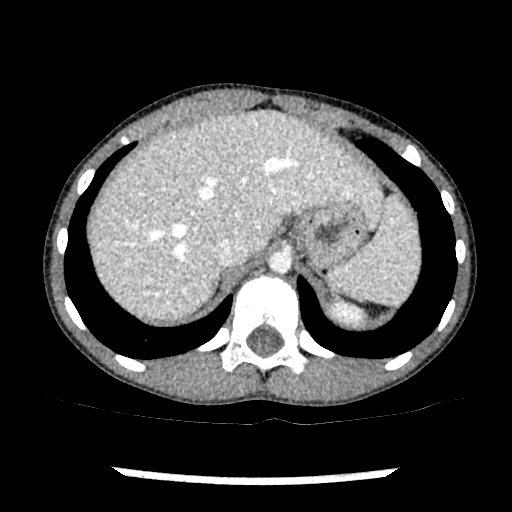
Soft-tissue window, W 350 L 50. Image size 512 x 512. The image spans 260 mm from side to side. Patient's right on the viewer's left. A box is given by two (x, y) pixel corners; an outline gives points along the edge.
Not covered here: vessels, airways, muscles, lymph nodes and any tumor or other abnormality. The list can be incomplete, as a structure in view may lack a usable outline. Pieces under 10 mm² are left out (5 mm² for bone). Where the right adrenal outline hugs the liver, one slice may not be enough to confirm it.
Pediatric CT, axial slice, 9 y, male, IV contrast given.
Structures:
Spinal canal: (247, 325)-(283, 356). Right lung at outline (124, 147) (130, 149) (107, 173) (85, 214) (83, 230) (91, 267) (110, 299) (124, 312) (152, 328) (178, 328) (197, 322) (209, 316) (229, 297) (229, 312) (213, 336) (180, 353) (148, 359) (115, 351) (89, 329) (68, 294) (64, 257) (74, 209) (98, 169). Left lung at outline (370, 138) (382, 142) (431, 181) (451, 221) (457, 264) (451, 296) (437, 324) (412, 347) (387, 357) (345, 355) (321, 345) (304, 324) (298, 288) (301, 277) (313, 291) (322, 316) (331, 325) (345, 332) (361, 333) (375, 332) (389, 324) (420, 281) (424, 248) (418, 210) (406, 192) (358, 146) (359, 141). Liver: outline (256, 111) (274, 111) (298, 118) (327, 135) (355, 158) (375, 178) (382, 191) (382, 211) (376, 228) (373, 231) (368, 229) (364, 213) (350, 201) (331, 201) (293, 211) (283, 218) (260, 251) (250, 251) (247, 243) (239, 238) (224, 239) (218, 244) (216, 259) (219, 269) (203, 302) (194, 312) (163, 320) (131, 313) (107, 291) (92, 258) (90, 227) (106, 188) (124, 166) (159, 138) (205, 120). Spleen at outline (390, 194) (398, 195) (412, 212) (421, 246) (417, 279) (407, 296) (395, 306) (346, 295) (331, 282) (327, 274) (372, 240) (384, 214) (384, 202). The stomach is at outline (332, 203) (350, 204) (359, 210) (365, 226) (366, 238) (352, 254) (323, 268) (312, 263) (306, 252) (304, 241) (292, 223) (300, 214). The right adrenal gland is at (205, 275)-(219, 303). Left adrenal gland at outline (309, 263) (317, 268) (341, 294) (332, 291) (326, 282) (310, 267). The left kidney is at (328, 299)-(368, 325). Bones: (57, 228)-(67, 252); (64, 297)-(84, 329); (77, 169)-(93, 193); (115, 355)-(144, 371); (121, 137)-(128, 143); outline (262, 276) (278, 278) (294, 291) (297, 300) (294, 334) (297, 340) (304, 330) (318, 345) (331, 352) (331, 357) (309, 352) (298, 342) (297, 351) (305, 359) (298, 373) (283, 364) (264, 369) (245, 361) (228, 371) (223, 367) (221, 355) (228, 347) (227, 342) (214, 349) (199, 349) (222, 328) (232, 334) (238, 293) (247, 282) with a hole (261, 323) (274, 326) (285, 341) (279, 351) (266, 358) (256, 355) (245, 341) (247, 335); (385, 352)-(411, 369); (402, 145)-(420, 165); (438, 300)-(454, 330); (441, 190)-(454, 213); (456, 240)-(465, 262). The skin surface is at outline (217, 83) (303, 90) (362, 106) (416, 139) (455, 185) (467, 211) (474, 241) (473, 294) (461, 324) (448, 343) (407, 379) (359, 401) (338, 406) (311, 407) (267, 401) (187, 404) (144, 391) (110, 375) (85, 356) (58, 324) (46, 293) (44, 247) (54, 210) (68, 178) (116, 126) (138, 110) (180, 90).